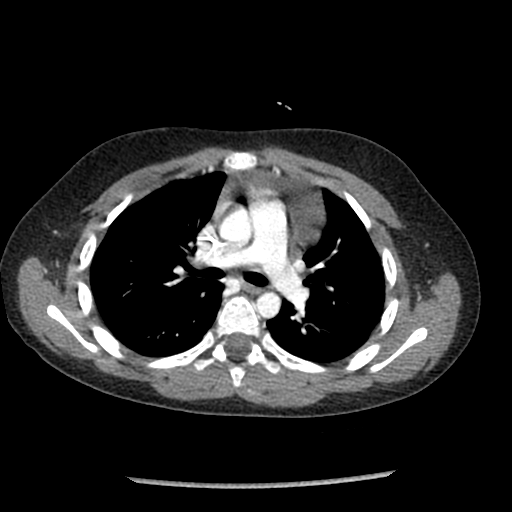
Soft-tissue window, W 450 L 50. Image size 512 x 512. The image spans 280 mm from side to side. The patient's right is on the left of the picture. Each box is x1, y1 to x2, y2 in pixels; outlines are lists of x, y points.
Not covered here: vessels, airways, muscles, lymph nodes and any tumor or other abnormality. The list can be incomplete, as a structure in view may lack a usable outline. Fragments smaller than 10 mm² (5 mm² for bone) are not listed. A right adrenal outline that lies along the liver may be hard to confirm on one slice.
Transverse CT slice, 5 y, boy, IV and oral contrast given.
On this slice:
Right lung: outline [215, 172, 223, 173, 225, 178, 211, 215, 193, 239, 189, 239, 185, 246, 179, 246, 194, 270, 202, 272, 217, 268, 222, 272, 216, 279, 223, 287, 215, 317, 201, 338, 186, 349, 167, 355, 145, 355, 123, 343, 102, 317, 90, 283, 94, 256, 112, 223, 129, 207, 173, 182, 193, 180] with a hole [177, 263, 197, 276, 168, 288, 162, 283, 173, 277, 171, 270]
Thymus: outline [247, 170, 263, 170, 272, 172, 283, 180, 283, 185, 278, 191, 258, 188, 240, 189, 232, 192, 225, 198, 222, 198, 220, 195, 224, 184, 228, 178, 238, 172]
Spinal canal: outline [233, 335, 244, 336, 249, 340, 251, 344, 251, 349, 249, 353, 243, 359, 233, 359, 226, 354, 224, 348, 225, 342, 229, 337]
Esophagus: x1=242 y1=283 x2=259 y2=294
Left lung: outline [326, 191, 342, 200, 363, 225, 379, 259, 383, 303, 375, 324, 360, 345, 337, 359, 317, 361, 283, 347, 272, 335, 267, 322, 277, 316, 287, 302, 293, 311, 289, 319, 299, 325, 303, 336, 308, 333, 309, 326, 320, 335, 330, 332, 306, 319, 310, 287, 304, 282, 309, 276, 327, 268, 326, 264, 340, 251, 342, 238, 338, 235, 333, 248, 322, 259, 312, 265, 307, 265, 304, 260, 304, 255, 320, 243, 328, 225, 324, 201] with a hole [325, 280, 336, 289, 333, 295, 323, 286]
Skeleton: outline [49, 305, 54, 305, 82, 338, 87, 342, 93, 344, 97, 348, 97, 350, 93, 352, 86, 348, 64, 325, 48, 315, 47, 307]; outline [90, 234, 93, 235, 95, 238, 95, 248, 87, 265, 81, 269, 78, 269, 77, 268, 81, 264, 80, 254, 84, 245, 90, 238]; x1=78 y1=282 x2=91 y2=314; outline [95, 326, 104, 329, 118, 343, 117, 350, 120, 354, 119, 357, 113, 356, 100, 345, 94, 335, 93, 328]; outline [128, 195, 131, 195, 131, 199, 127, 205, 109, 224, 103, 227, 101, 226, 107, 221, 107, 215, 115, 207, 119, 205]; outline [209, 332, 213, 337, 212, 344, 199, 353, 187, 364, 177, 365, 169, 368, 157, 368, 150, 364, 157, 360, 180, 354, 193, 348, 200, 343]; x1=194 y1=360 x2=211 y2=370; x1=212 y1=344 x2=225 y2=360; outline [235, 297, 243, 297, 250, 305, 258, 324, 257, 335, 253, 333, 247, 334, 241, 331, 233, 331, 231, 333, 223, 333, 219, 335, 219, 314, 223, 310, 226, 303]; outline [235, 153, 244, 153, 253, 156, 255, 159, 254, 164, 242, 169, 236, 169, 229, 166, 226, 163, 226, 158, 231, 154]; x1=230 y1=368 x2=244 y2=386; outline [253, 345, 259, 346, 266, 361, 271, 362, 279, 367, 279, 369, 275, 373, 270, 371, 262, 361, 259, 360, 251, 363, 248, 360, 247, 357, 252, 351]; outline [266, 334, 284, 351, 293, 356, 311, 362, 322, 369, 320, 371, 315, 372, 306, 372, 298, 369, 292, 369, 284, 365, 271, 351, 264, 346, 262, 340]; outline [347, 193, 357, 202, 370, 220, 370, 224, 368, 227, 366, 227, 348, 202, 345, 196]; outline [371, 345, 377, 345, 379, 347, 376, 354, 362, 366, 353, 370, 348, 369, 351, 361, 356, 354]; outline [421, 327, 427, 330, 426, 336, 422, 340, 406, 348, 380, 369, 376, 371, 371, 370, 371, 367, 373, 365, 381, 363, 390, 357, 415, 330]; outline [392, 300, 396, 300, 398, 302, 396, 314, 389, 328, 383, 333, 381, 319, 389, 303]; outline [384, 249, 389, 251, 396, 266, 396, 279, 392, 285, 390, 284, 390, 281, 386, 276, 383, 266, 382, 254]
Outer skin contour: outline [165, 126, 234, 131, 331, 129, 367, 138, 395, 154, 456, 223, 475, 259, 480, 289, 479, 314, 471, 338, 457, 359, 428, 386, 398, 401, 352, 413, 306, 418, 205, 415, 151, 406, 93, 389, 48, 364, 20, 338, 10, 322, 1, 299, 1, 248, 26, 212, 86, 153, 122, 134]